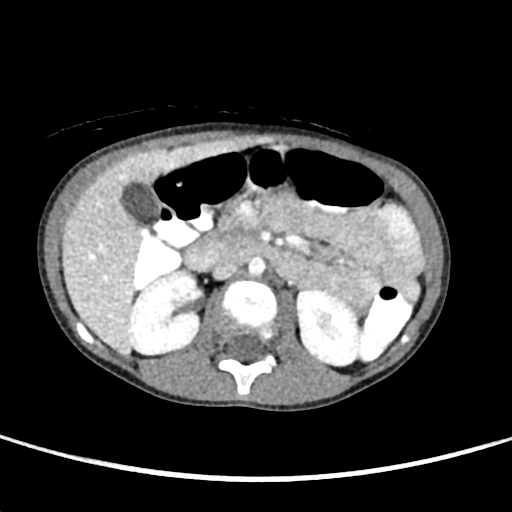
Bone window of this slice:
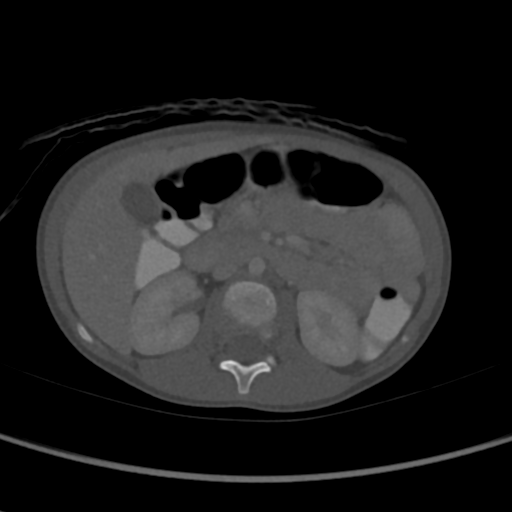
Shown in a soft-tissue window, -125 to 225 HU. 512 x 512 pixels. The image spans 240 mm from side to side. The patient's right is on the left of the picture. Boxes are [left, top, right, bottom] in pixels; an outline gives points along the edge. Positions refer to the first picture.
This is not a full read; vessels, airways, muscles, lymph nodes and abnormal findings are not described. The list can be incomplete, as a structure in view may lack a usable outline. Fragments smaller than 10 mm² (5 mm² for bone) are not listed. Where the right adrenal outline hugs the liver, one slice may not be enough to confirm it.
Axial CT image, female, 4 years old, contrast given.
On this slice:
[{"structure": "liver", "location": ["outline 250,136 264,136 269,140 191,159 162,171 150,181 132,178 120,185 117,193 119,208 137,228 139,239 126,323 130,351 124,354 116,350 83,320 66,287 63,237 74,204 101,172 128,156"]},
{"structure": "gallbladder", "location": ["[120, 181, 157, 225]"]},
{"structure": "right kidney", "location": ["outline 179,271 190,273 196,284 192,299 173,314 196,314 197,333 189,343 173,351 161,354 141,353 132,346 128,338 128,323 136,300 149,284"]},
{"structure": "large intestine", "location": ["outline 233,151 239,152 246,164 243,189 218,208 209,231 181,249 181,264 177,269 153,278 138,290 134,289 141,227 152,227 160,220 153,182 201,158", "outline 297,146 321,148 370,165 386,180 387,189 384,195 371,205 342,214 300,205 293,195 284,159 284,152", "outline 385,283 398,287 403,297 412,303 412,311 406,323 382,353 372,361 363,361 360,357 360,327 366,318 374,293"]},
{"structure": "duodenum", "location": ["[183, 231, 226, 271]", "outline 246,236 252,237 266,244 296,253 304,257 308,263 306,275 300,280 287,279 281,276 272,267 268,259 263,254 253,251 245,246 244,238"]},
{"structure": "small intestine", "location": ["outline 286,188 299,207 333,216 358,212 382,200 400,203 415,224 423,252 423,266 417,276 417,299 408,299 396,283 384,281 373,290 365,312 359,316 328,290 321,287 301,289 299,286 299,282 308,275 311,260 357,267 356,261 333,243 307,235 275,233 268,228 252,231 241,225 225,231 218,228 220,215 243,199 251,200 259,209 263,195"]},
{"structure": "pancreas", "location": ["[225, 229, 251, 265]"]},
{"structure": "spinal canal", "location": ["[235, 337, 261, 361]"]},
{"structure": "stomach", "location": ["[248, 146, 287, 192]"]},
{"structure": "left kidney", "location": ["outline 307,289 327,292 354,314 359,333 359,353 350,363 345,365 327,363 313,356 304,347 298,320 297,300 298,294"]},
{"structure": "bones", "location": ["[77, 324, 92, 342]", "outline 268,356 271,356 274,361 274,364 270,365 271,370 269,372 262,372 258,374 249,385 249,391 246,394 240,394 238,392 238,385 233,374 219,367 219,363 225,359 232,359 243,366 249,366 256,362 265,360", "[223, 281, 275, 326]"]},
{"structure": "skin surface", "location": ["outline 262,114 314,122 351,134 399,161 419,177 439,208 449,241 449,281 443,306 422,344 404,364 377,383 331,405 306,411 267,412 240,407 200,407 161,399 94,363 59,326 44,294 37,264 37,233 42,212 63,175 82,158 103,146 175,124"]}]